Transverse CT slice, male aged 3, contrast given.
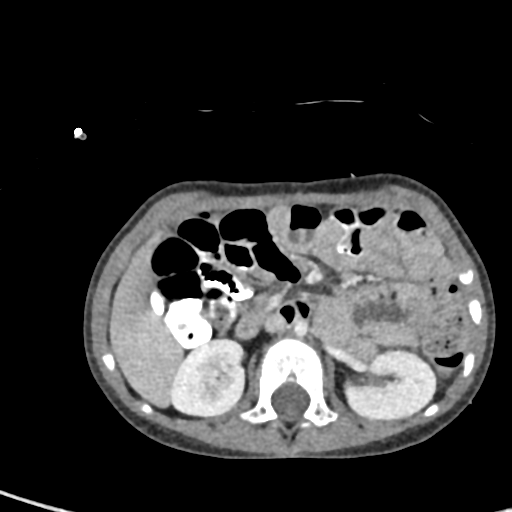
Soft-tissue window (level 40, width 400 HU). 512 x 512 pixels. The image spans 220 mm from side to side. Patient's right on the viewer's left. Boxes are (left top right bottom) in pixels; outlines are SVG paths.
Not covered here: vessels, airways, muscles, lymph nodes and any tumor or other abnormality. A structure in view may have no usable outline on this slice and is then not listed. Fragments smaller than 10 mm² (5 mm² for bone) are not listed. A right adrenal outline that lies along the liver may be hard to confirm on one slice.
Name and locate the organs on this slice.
- Liver: outline M150 238L153 243L147 254L150 274L146 287L147 301L182 352L171 383L168 404L163 408L150 403L128 382L116 361L110 341V318L118 284L137 250Z; 12.3 cm²
- Large intestine: outline M204 209L217 216L224 262L254 288V293L249 308L235 318L224 336L187 349L180 346L152 309L147 293L152 281L149 257L156 243L172 226Z; outline M445 279H452L457 283L463 296L468 319L465 357L459 370L449 379L437 373L421 350L427 289L434 282Z; 24.7 cm²
- Right kidney: outline M218 339L233 340L242 350L240 365L244 383L238 401L230 409L216 416H196L178 410L172 404L171 394L179 367L193 350Z; 8.4 cm²
- Small intestine: outline M294 202L314 204L323 214L341 205L406 206L417 211L429 223L452 263L454 276L437 279L426 286L416 345H380L370 359L361 361L317 339L304 320L288 325L277 314L283 298L280 291L274 292L264 305L252 306L256 288L225 261L219 221L224 214L238 208L268 209Z; 47.2 cm²
- Duodenum: outline M256 307H260L263 310L265 319L258 333L255 336L249 339H241L235 333L237 323L242 315L250 312Z; 1.3 cm²
- Spinal canal: outline M285 386L299 387L304 392L308 400L307 406L304 411L293 418H287L282 416L273 404L274 395L277 391Z
- Left kidney: outline M396 350L411 352L430 366L436 377L435 392L427 404L407 417L394 420L364 418L348 404L343 383L345 380H351L360 386L385 387L395 377L375 375L369 368L378 355Z; 8.2 cm²
- Bones: (103 354 113 369); (143 405 150 411); outline M284 339L298 340L315 352L321 367L323 400L328 410L336 414L334 420L317 425L306 418L304 414L310 405V395L297 382L286 381L282 382L270 396V404L276 414L274 419L253 422L242 417V414L252 410L258 403L262 364L268 350Z; (426 407 435 415); (459 270 472 283); (464 354 473 375); (469 300 481 323)
- Skin surface: outline M369 173L406 176L436 193L473 243L489 279L495 312L491 358L477 392L449 424L415 445L380 455L345 459H226L164 445L139 431L116 410L99 387L88 364L83 337L84 306L92 274L102 253L149 197L165 187L191 180L299 182Z